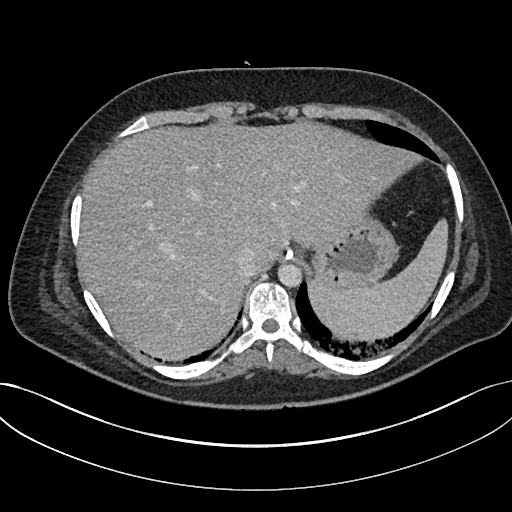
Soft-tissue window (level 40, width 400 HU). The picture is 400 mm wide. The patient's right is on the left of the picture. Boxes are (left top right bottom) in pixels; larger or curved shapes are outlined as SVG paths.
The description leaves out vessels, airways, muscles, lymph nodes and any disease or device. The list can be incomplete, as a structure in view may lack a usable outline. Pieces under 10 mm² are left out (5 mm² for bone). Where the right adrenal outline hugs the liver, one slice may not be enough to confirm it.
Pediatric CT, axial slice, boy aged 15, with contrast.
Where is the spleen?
Outline M441 220H445L447 227L441 271L426 301L404 327L381 339L359 340L339 335L323 321L310 297V286L315 279L345 289L383 283L412 263Z.
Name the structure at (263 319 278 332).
Vertebral canal.
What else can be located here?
- Liver: outline M304 121L327 124L419 154L423 159L386 189L364 216L314 249H306L295 240L282 244L272 265L249 280L230 329L210 348L189 357L170 360L145 353L129 343L112 325L90 290L80 253V226L86 195L106 154L119 142L162 126L230 125L249 128Z
- Esophagus: (278 246 296 263)
- Left lung: outline M302 286L305 287L307 300L315 317L329 333L328 339L325 336H313L302 322V319L296 308V298L298 295V291Z; outline M368 121L386 124L388 126L398 128L410 134L422 142L434 154V157H428L413 149H408L405 147H401L399 145H391L389 143L380 141L372 134L368 128Z
- Stomach: outline M366 217L381 223L396 242L397 252L390 268L377 282L367 286L343 287L319 279L312 266L315 252L339 232Z
- Bone: (71 197 81 242); outline M85 292H88L97 303L107 321L110 331L109 333L101 326L90 310L84 298Z; outline M142 118L145 119V127L130 133L123 134L124 131Z; outline M197 362L216 363L199 375L183 379L164 375L156 368L157 366L180 367Z; outline M259 284L277 285L285 291L291 314L288 322L290 328L302 342L308 343L317 352L352 362H367L387 356L389 358L382 365L370 371L352 374L328 367L302 348H298L282 337L273 340L258 338L241 351L233 350L231 346L252 327L250 295Z with a hole M272 316L280 326L277 331L267 333L262 329L261 324L266 318Z; (243 320 246 325); (266 344 273 358); (294 319 299 327); outline M450 273L453 275V282L451 287L440 308L433 315L432 308L434 301L444 280Z; outline M448 167H451L453 169L459 184L463 211L461 217L459 216L456 208L454 194L448 178Z
- Body surface (skin): outline M242 66L348 68L373 72L403 82L439 105L475 148L510 214V325L493 337L378 391L345 401L291 410L286 407L242 411L164 401L89 373L25 338L15 327L8 306L14 255L34 200L70 139L107 102L145 80L185 70L238 69Z